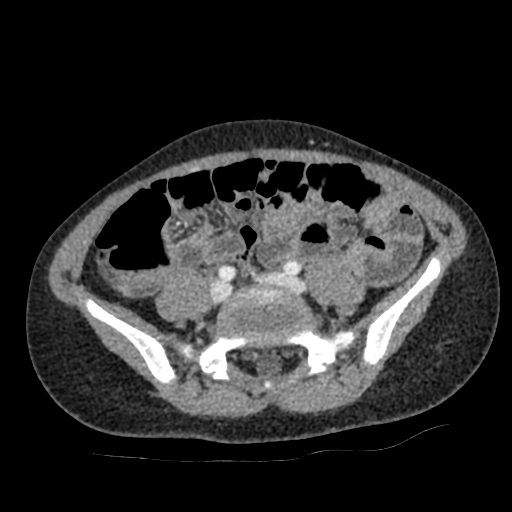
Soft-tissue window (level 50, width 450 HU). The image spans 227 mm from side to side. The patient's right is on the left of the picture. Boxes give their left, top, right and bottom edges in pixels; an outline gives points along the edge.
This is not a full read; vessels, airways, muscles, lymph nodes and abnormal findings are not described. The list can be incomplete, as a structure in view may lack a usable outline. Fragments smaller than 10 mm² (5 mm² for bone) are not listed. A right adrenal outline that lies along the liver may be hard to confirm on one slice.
Axial CT, male, 5 years old, with intravenous contrast.
Anatomy:
[{"structure": "small intestine", "location": ["outline (250, 157) (352, 162) (374, 172) (415, 209) (423, 224) (423, 247) (413, 270) (401, 282) (383, 287) (365, 282) (330, 255) (318, 255) (306, 263) (294, 258) (274, 271) (265, 271) (254, 263) (261, 236) (252, 223) (241, 221) (236, 225) (235, 233) (242, 246) (231, 255) (230, 263) (212, 269) (175, 269) (162, 282) (158, 292) (144, 299) (123, 297) (108, 287) (106, 283) (114, 275) (162, 270) (174, 264) (167, 245) (167, 233) (174, 214) (172, 202) (165, 192) (149, 186) (148, 182)"]},
{"structure": "large intestine", "location": ["outline (141, 186) (162, 192) (171, 206) (172, 216) (165, 230) (165, 248) (171, 264) (156, 269) (119, 271) (103, 279) (94, 269) (93, 238) (114, 209)", "outline (242, 223) (250, 224) (257, 232) (259, 237) (253, 252) (252, 268) (249, 273) (243, 272) (233, 261) (233, 256) (244, 249) (244, 244) (237, 228) (238, 225)"]},
{"structure": "skeleton", "location": ["outline (88, 300) (93, 301) (119, 320) (155, 339) (161, 345) (173, 371) (174, 377) (167, 382) (162, 382) (157, 379) (149, 369) (139, 350) (125, 335) (91, 314) (86, 305)", "outline (220, 338) (243, 338) (245, 340) (243, 344) (228, 349) (225, 352) (225, 359) (227, 364) (225, 372) (228, 377) (227, 379) (214, 378) (214, 372) (205, 372) (202, 369) (199, 362) (199, 358) (202, 353)", "outline (304, 331) (310, 331) (314, 335) (330, 341) (334, 340) (338, 334) (347, 332) (351, 332) (353, 338) (346, 345) (342, 345) (340, 343) (337, 345) (338, 348) (334, 353) (334, 360) (330, 363) (324, 362) (322, 364) (325, 367) (323, 371) (310, 373) (311, 368) (307, 361) (308, 349) (300, 343) (288, 341) (293, 336) (296, 336)", "outline (433, 258) (439, 261) (439, 273) (407, 303) (394, 324) (383, 355) (375, 363) (366, 361) (364, 358) (364, 351) (369, 327) (378, 317) (408, 292) (421, 277)"]},
{"structure": "outer skin contour", "location": ["outline (252, 119) (302, 122) (341, 134) (430, 176) (470, 207) (489, 240) (499, 284) (497, 324) (485, 356) (457, 391) (422, 413) (398, 421) (307, 439) (225, 444) (190, 439) (123, 437) (85, 425) (50, 396) (35, 371) (28, 349) (28, 290) (43, 246) (60, 224) (85, 201) (165, 145) (207, 126)"]}]